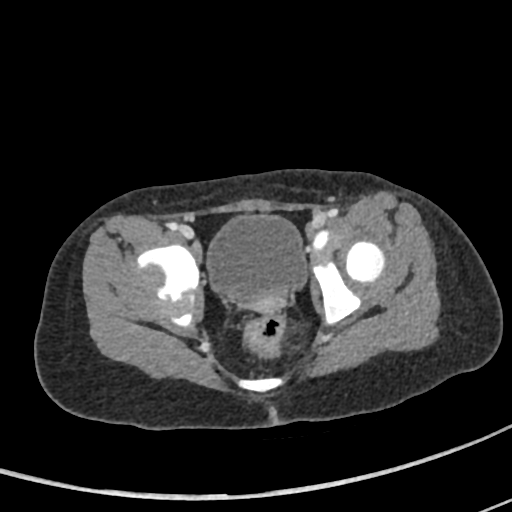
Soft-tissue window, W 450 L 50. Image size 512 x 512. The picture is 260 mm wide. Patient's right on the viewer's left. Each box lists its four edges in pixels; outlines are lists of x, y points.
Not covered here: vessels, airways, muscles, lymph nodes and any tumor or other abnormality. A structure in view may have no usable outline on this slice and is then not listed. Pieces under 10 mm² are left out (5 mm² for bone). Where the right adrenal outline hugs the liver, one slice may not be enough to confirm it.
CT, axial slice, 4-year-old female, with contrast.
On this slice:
| Organ or tissue | Where |
|---|---|
| Bladder | outline (237, 215) (275, 215) (295, 226) (301, 236) (306, 264) (306, 282) (302, 288) (250, 302) (215, 292) (206, 268) (206, 255) (218, 232) |
| Rectum | left=241, top=314, right=287, bottom=358 |
| Uterus with cervix | left=249, top=297, right=285, bottom=312 |
| Head of the left femur | left=346, top=242, right=384, bottom=282 |
| Remaining bones | outline (172, 245) (179, 245) (185, 248) (193, 258) (198, 271) (197, 285) (194, 288) (183, 291) (181, 293) (181, 298) (175, 301) (173, 301) (168, 294) (165, 299) (158, 296) (158, 291) (165, 285) (166, 280) (166, 274) (161, 266) (150, 262) (141, 267) (138, 263) (138, 258) (143, 253) (155, 248); left=173, top=314, right=191, bottom=325; left=240, top=379, right=281, bottom=390; outline (330, 262) (335, 266) (344, 285) (360, 301) (358, 307) (337, 321) (331, 323) (329, 323) (326, 319) (322, 289) (313, 269) (314, 267) (320, 265) (326, 266); left=314, top=231, right=327, bottom=249 |
| Body surface (skin) | outline (297, 168) (363, 172) (381, 177) (427, 198) (456, 222) (482, 259) (502, 310) (499, 345) (484, 365) (388, 409) (334, 421) (295, 423) (266, 429) (153, 431) (85, 419) (66, 411) (51, 399) (36, 371) (35, 333) (52, 262) (64, 241) (83, 220) (110, 200) (140, 188) |